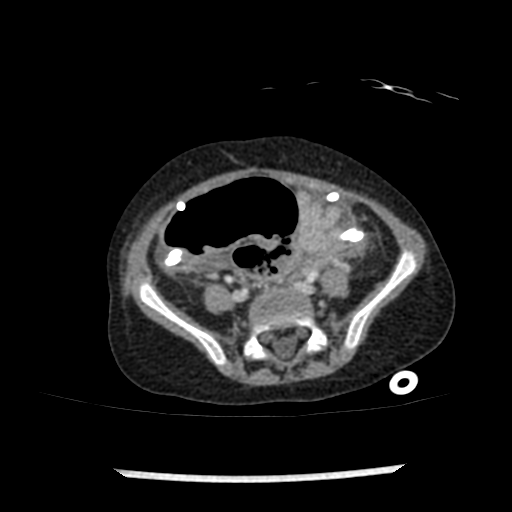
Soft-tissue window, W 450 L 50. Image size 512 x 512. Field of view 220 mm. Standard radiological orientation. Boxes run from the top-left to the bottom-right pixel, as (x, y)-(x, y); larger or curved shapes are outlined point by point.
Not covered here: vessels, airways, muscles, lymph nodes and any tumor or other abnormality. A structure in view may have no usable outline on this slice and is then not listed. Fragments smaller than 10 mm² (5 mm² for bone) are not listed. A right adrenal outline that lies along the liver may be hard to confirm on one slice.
Pediatric CT, axial slice, female under 2 years old, IV and oral contrast given.
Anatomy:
[{"structure": "small intestine", "location": ["outline (299, 190) (303, 190) (311, 199) (327, 195) (344, 203) (365, 231) (368, 242) (366, 254) (356, 259) (324, 255) (313, 265) (304, 265) (306, 253) (297, 240) (304, 214) (304, 205) (298, 193)"], "area": "6.9 cm²"},
{"structure": "large intestine", "location": ["outline (251, 174) (276, 177) (289, 186) (301, 202) (302, 215) (295, 238) (304, 256) (284, 282) (247, 281) (226, 268) (202, 273) (177, 273) (155, 263) (154, 250) (160, 230) (171, 211) (196, 194)"], "area": "22.9 cm²"},
{"structure": "bones", "location": ["outline (146, 283) (153, 290) (162, 303) (172, 313) (191, 326) (206, 333) (216, 342) (224, 357) (223, 363) (216, 363) (200, 340) (191, 332) (142, 300) (140, 296) (140, 288) (143, 284)", "(245, 336)-(265, 357)", "(297, 319)-(325, 350)", "outline (405, 252) (411, 254) (413, 257) (415, 264) (413, 270) (393, 287) (370, 310) (363, 323) (356, 344) (352, 347) (348, 347) (346, 345) (346, 339) (354, 316) (366, 306) (389, 282)"]},
{"structure": "skin surface", "location": ["outline (272, 137) (298, 138) (343, 154) (380, 177) (415, 209) (451, 279) (454, 302) (444, 333) (433, 347) (396, 371) (359, 388) (312, 399) (278, 398) (225, 404) (141, 387) (121, 369) (109, 335) (112, 295) (107, 265) (110, 245) (122, 215) (140, 189) (163, 166) (181, 154) (207, 144)"]}]